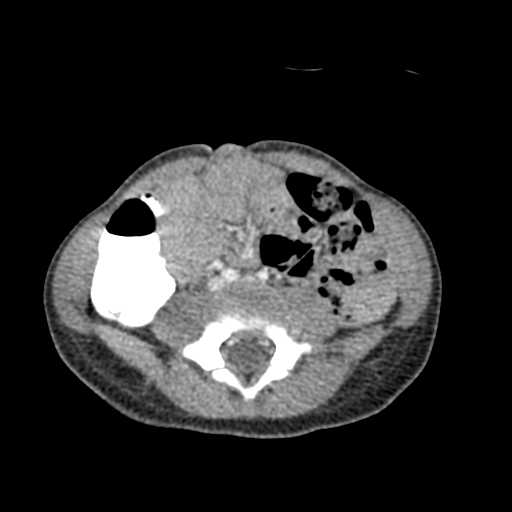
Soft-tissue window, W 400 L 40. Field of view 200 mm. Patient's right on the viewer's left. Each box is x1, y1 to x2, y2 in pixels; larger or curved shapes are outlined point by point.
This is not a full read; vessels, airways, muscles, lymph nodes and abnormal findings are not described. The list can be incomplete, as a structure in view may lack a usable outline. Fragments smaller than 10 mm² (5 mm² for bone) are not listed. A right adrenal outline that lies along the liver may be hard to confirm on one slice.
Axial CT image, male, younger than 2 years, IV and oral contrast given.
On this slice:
Large intestine: outline [145, 189, 158, 192, 169, 204, 169, 210, 157, 217, 156, 232, 160, 240, 158, 253, 165, 259, 165, 268, 175, 280, 175, 290, 150, 323, 130, 327, 102, 318, 92, 305, 90, 289, 99, 258, 98, 245, 107, 219, 123, 199, 136, 196]; outline [293, 169, 347, 186, 369, 202, 375, 228, 391, 253, 398, 283, 395, 305, 382, 321, 358, 328, 342, 326, 330, 319, 310, 297, 308, 286, 320, 271, 346, 291, 356, 288, 359, 278, 351, 261, 331, 260, 324, 255, 322, 226, 301, 212, 290, 199, 283, 179]
Small intestine: outline [229, 156, 250, 158, 281, 170, 280, 184, 290, 205, 321, 230, 321, 258, 329, 263, 350, 264, 356, 277, 352, 287, 341, 287, 326, 269, 320, 268, 311, 274, 302, 289, 275, 297, 249, 269, 235, 268, 220, 257, 207, 265, 197, 283, 178, 283, 163, 252, 160, 236, 160, 222, 170, 213, 172, 205, 154, 185, 199, 172]
Bones: outline [236, 315, 237, 319, 243, 320, 247, 326, 250, 320, 257, 319, 263, 323, 232, 331, 218, 348, 224, 361, 223, 366, 244, 389, 254, 386, 259, 381, 269, 367, 276, 350, 274, 341, 266, 333, 267, 325, 273, 324, 281, 327, 297, 344, 306, 343, 310, 346, 308, 351, 303, 351, 299, 355, 284, 377, 273, 379, 250, 398, 246, 398, 238, 388, 215, 379, 212, 369, 204, 369, 196, 361, 183, 354, 184, 348, 196, 342, 209, 324, 220, 321, 224, 316, 234, 317]
Skin surface: outline [265, 140, 295, 142, 331, 156, 367, 184, 400, 202, 420, 222, 435, 251, 441, 276, 439, 319, 425, 365, 411, 384, 380, 411, 352, 423, 291, 437, 245, 438, 167, 429, 147, 425, 119, 413, 69, 369, 52, 341, 44, 310, 44, 283, 57, 248, 80, 220, 107, 202, 130, 175, 152, 157, 184, 145]